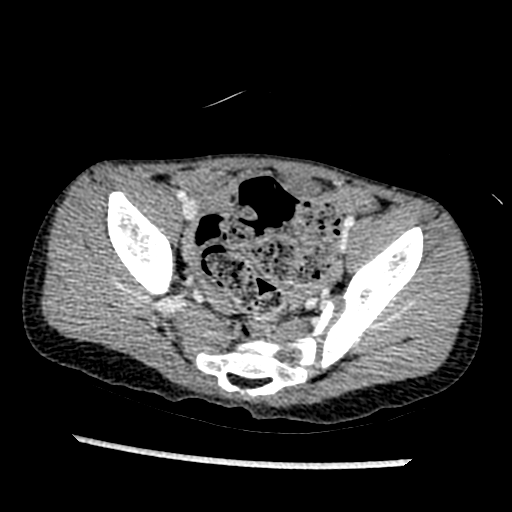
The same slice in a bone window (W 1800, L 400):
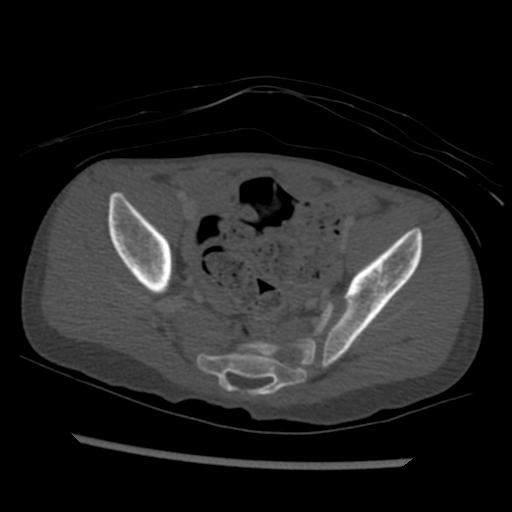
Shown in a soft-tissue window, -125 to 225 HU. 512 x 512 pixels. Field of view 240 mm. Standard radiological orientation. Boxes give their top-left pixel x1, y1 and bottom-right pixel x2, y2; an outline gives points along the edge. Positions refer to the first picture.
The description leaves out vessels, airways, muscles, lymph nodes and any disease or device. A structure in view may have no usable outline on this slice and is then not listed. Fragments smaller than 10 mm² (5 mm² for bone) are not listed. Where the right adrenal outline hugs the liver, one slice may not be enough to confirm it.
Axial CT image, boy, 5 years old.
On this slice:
| Structure | Location |
|---|---|
| Large intestine | outline [180, 169, 292, 172, 365, 190, 374, 196, 375, 209, 369, 213, 349, 215, 344, 220, 333, 272, 326, 287, 306, 295, 295, 317, 279, 322, 268, 336, 245, 340, 236, 336, 224, 320, 207, 309, 200, 288, 188, 269, 183, 240, 198, 208, 188, 192, 175, 188, 169, 181, 172, 174] |
| Skeleton | outline [118, 191, 165, 236, 169, 243, 172, 272, 167, 289, 162, 293, 152, 293, 146, 289, 131, 274, 112, 244, 107, 221, 108, 202, 110, 194]; outline [256, 341, 275, 344, 278, 349, 271, 356, 290, 368, 303, 368, 307, 372, 305, 380, 286, 385, 270, 394, 251, 395, 247, 390, 269, 384, 273, 378, 270, 376, 247, 377, 227, 371, 225, 373, 226, 379, 237, 388, 228, 391, 219, 385, 216, 375, 203, 371, 197, 365, 196, 358, 201, 353, 207, 355, 230, 354, 243, 344]; x1=293 y1=337 x2=316 y2=365; x1=313 y1=301 x2=333 y2=335; outline [415, 227, 422, 234, 422, 253, 413, 275, 362, 332, 359, 339, 335, 361, 323, 367, 321, 361, 324, 342, 330, 328, 346, 307, 344, 294, 352, 278, 403, 233] |
| Outer skin contour | outline [225, 153, 270, 154, 314, 160, 419, 192, 439, 203, 467, 239, 481, 284, 481, 334, 475, 354, 462, 375, 443, 391, 415, 403, 352, 421, 318, 425, 261, 419, 237, 409, 202, 401, 168, 400, 105, 383, 42, 356, 31, 344, 24, 328, 22, 290, 36, 234, 62, 190, 83, 170, 105, 160, 185, 158] |